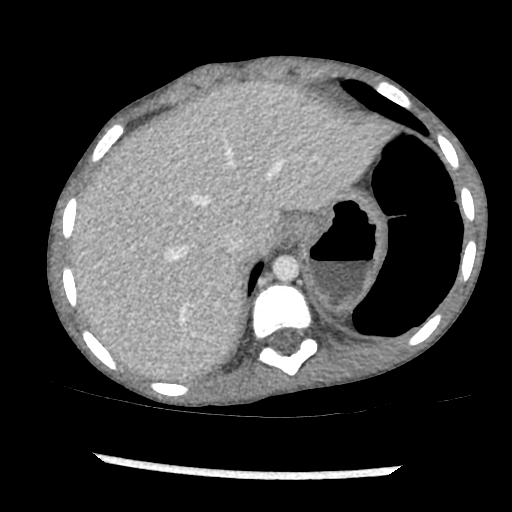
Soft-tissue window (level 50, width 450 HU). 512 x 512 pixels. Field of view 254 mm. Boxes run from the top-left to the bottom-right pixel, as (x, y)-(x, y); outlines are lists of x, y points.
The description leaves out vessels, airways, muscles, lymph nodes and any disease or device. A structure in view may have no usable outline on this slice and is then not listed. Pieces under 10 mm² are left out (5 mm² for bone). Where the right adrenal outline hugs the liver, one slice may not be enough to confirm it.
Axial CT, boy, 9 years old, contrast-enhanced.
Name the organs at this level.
Liver, right lung, spinal canal, esophagus, stomach, heart, left lung and large intestine.
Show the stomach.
Outline (354, 185) (362, 186) (379, 210) (384, 232) (383, 252) (375, 276) (363, 296) (349, 310) (334, 314) (317, 300) (296, 247) (304, 234) (305, 216) (328, 207).
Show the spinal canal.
Outline (288, 327) (293, 328) (298, 332) (300, 341) (298, 346) (292, 351) (282, 352) (272, 346) (271, 337) (276, 330).
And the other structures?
- Liver: outline (245, 80) (291, 86) (335, 108) (376, 116) (393, 124) (396, 129) (357, 179) (326, 205) (319, 209) (281, 212) (273, 231) (270, 251) (256, 255) (245, 264) (241, 321) (235, 346) (227, 361) (197, 379) (152, 379) (122, 363) (102, 343) (84, 314) (72, 262) (72, 239) (80, 199) (99, 165) (134, 129) (206, 92)
- Right lung: (248, 262)-(262, 291)
- Esophagus: outline (289, 213) (297, 213) (303, 217) (304, 230) (299, 241) (293, 248) (283, 250) (276, 245) (276, 230) (281, 218) (285, 214)
- Heart: outline (322, 81) (332, 81) (339, 85) (355, 100) (357, 103) (357, 107) (340, 107) (320, 97) (309, 89) (309, 86) (311, 84)
- Left lung: outline (343, 80) (358, 80) (360, 82) (364, 82) (388, 100) (409, 111) (426, 128) (427, 134) (423, 135) (411, 127) (385, 117) (377, 111) (369, 109) (353, 97) (341, 85)
- Large intestine: outline (403, 130) (430, 141) (453, 176) (464, 219) (463, 256) (450, 293) (423, 324) (398, 339) (374, 341) (361, 337) (350, 318) (376, 280) (387, 249) (386, 221) (368, 187) (367, 177) (382, 147)
- Skeleton: outline (73, 198) (76, 202) (76, 215) (71, 234) (68, 237) (66, 237) (63, 234) (62, 227) (63, 211) (68, 202); (63, 269)-(76, 305); outline (84, 332) (89, 332) (107, 350) (114, 362) (114, 369) (106, 365) (92, 352) (83, 338); outline (115, 125) (119, 125) (122, 128) (122, 132) (100, 158) (93, 160) (94, 150) (99, 141) (108, 130); (152, 383)-(187, 396); outline (276, 285) (292, 287) (302, 295) (309, 314) (309, 323) (299, 328) (282, 326) (263, 337) (259, 337) (256, 335) (254, 329) (255, 302) (263, 291); outline (307, 339) (311, 339) (315, 342) (316, 350) (300, 364) (296, 372) (292, 375) (276, 366) (270, 365) (262, 361) (259, 358) (261, 352) (265, 348) (270, 348) (281, 356) (289, 357) (292, 354) (294, 354) (300, 348) (302, 342); (377, 82)-(409, 107); (409, 315)-(440, 344); (438, 135)-(458, 167); (461, 188)-(474, 220); (461, 241)-(476, 280)
- Outer skin contour: outline (277, 55) (330, 59) (378, 74) (405, 90) (451, 131) (475, 166) (485, 193) (487, 228) (477, 278) (459, 314) (433, 344) (405, 363) (378, 375) (226, 407) (183, 407) (152, 401) (122, 387) (98, 370) (78, 349) (58, 317) (47, 276) (48, 237) (56, 203) (86, 149) (121, 109) (199, 66)